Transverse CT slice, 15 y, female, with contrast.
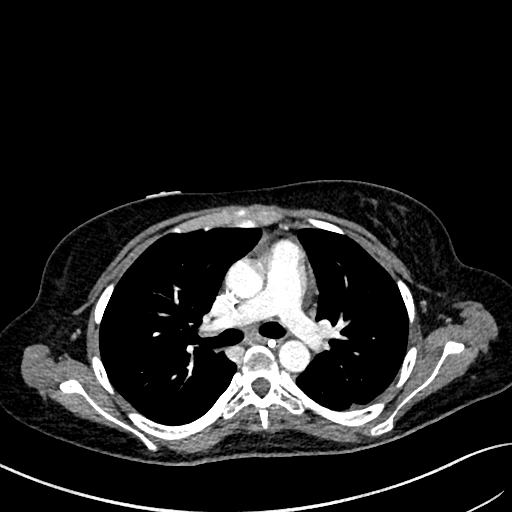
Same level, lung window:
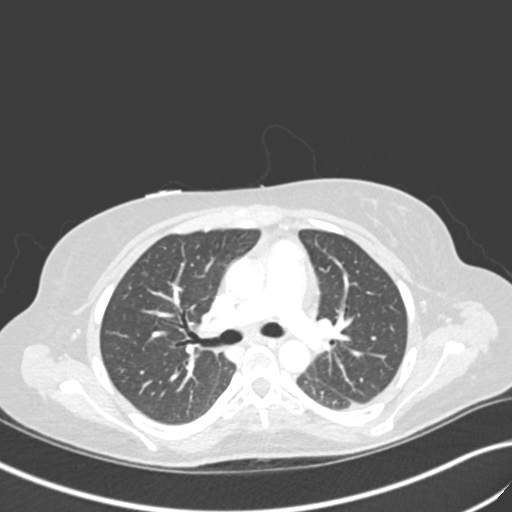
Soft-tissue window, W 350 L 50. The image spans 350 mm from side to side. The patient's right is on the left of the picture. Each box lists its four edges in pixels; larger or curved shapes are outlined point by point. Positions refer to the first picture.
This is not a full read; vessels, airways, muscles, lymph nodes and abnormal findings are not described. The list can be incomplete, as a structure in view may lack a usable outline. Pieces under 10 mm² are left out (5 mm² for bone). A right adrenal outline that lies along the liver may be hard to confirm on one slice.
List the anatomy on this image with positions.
- Right lung: outline (220, 227) (258, 228) (261, 231) (254, 247) (228, 268) (210, 309) (197, 328) (199, 335) (205, 338) (229, 328) (243, 334) (238, 343) (224, 351) (236, 370) (225, 390) (204, 414) (180, 425) (159, 423) (140, 413) (112, 385) (100, 356) (100, 323) (122, 275) (157, 239) (169, 233)
- Spinal canal: outline (260, 377) (267, 379) (270, 382) (270, 386) (267, 393) (262, 397) (254, 392) (251, 385) (251, 383) (254, 380)
- Esophagus: left=261, top=338, right=282, bottom=350
- Left lung: outline (302, 228) (335, 232) (357, 242) (389, 273) (403, 300) (408, 317) (405, 355) (393, 381) (368, 403) (344, 410) (330, 409) (310, 398) (296, 383) (296, 378) (313, 357) (326, 350) (329, 341) (339, 333) (326, 319) (316, 319) (318, 290) (297, 236)
- Left breast: outline (361, 192) (370, 192) (379, 196) (389, 197) (403, 204) (412, 215) (413, 226) (411, 232) (403, 236) (396, 235) (376, 225) (368, 215) (360, 199) (359, 194)
- Bones: outline (71, 379) (74, 379) (82, 387) (87, 396) (104, 412) (133, 430) (142, 434) (155, 447) (153, 449) (149, 448) (145, 442) (133, 431) (105, 417) (82, 394) (77, 392) (63, 392) (60, 388) (60, 384); outline (95, 357) (101, 362) (103, 366) (112, 392) (108, 391) (96, 377) (92, 365) (92, 360); outline (109, 286) (112, 287) (112, 290) (101, 315) (101, 318) (97, 322) (94, 316) (95, 308) (102, 294); outline (274, 362) (280, 374) (283, 371) (288, 374) (308, 398) (323, 408) (334, 412) (349, 412) (375, 404) (383, 406) (374, 418) (352, 426) (328, 419) (303, 403) (300, 413) (293, 413) (280, 404) (271, 403) (261, 408) (267, 411) (267, 426) (264, 427) (259, 411) (261, 408) (249, 403) (230, 417) (225, 418) (222, 412) (199, 431) (177, 439) (165, 439) (148, 433) (130, 418) (130, 414) (138, 414) (163, 426) (189, 424) (202, 417) (214, 405) (230, 385) (234, 375) (243, 374) (244, 366) (249, 371) (269, 370) with a hole (258, 376) (270, 381) (270, 390) (263, 398) (257, 396) (250, 385); left=241, top=221, right=253, bottom=226; outline (255, 345) (263, 346) (268, 349) (272, 354) (273, 359) (259, 351) (253, 353) (245, 362) (243, 360) (245, 353); left=310, top=220, right=342, bottom=232; outline (449, 341) (461, 343) (463, 344) (464, 348) (460, 352) (448, 354) (443, 359) (433, 379) (409, 398) (398, 410) (398, 412) (393, 416) (392, 426) (390, 429) (378, 435) (373, 434) (371, 431) (372, 429) (386, 421) (392, 415) (397, 405) (420, 387) (430, 377) (442, 357) (445, 345); outline (398, 282) (401, 282) (407, 288) (411, 295) (414, 312) (413, 318) (411, 320) (406, 304) (404, 302) (404, 299) (398, 286); outline (412, 348) (415, 348) (416, 350) (414, 364) (405, 381) (399, 386) (398, 382) (400, 380) (405, 357)
- Skin surface: outline (312, 180) (368, 182) (414, 198) (440, 220) (463, 262) (510, 282) (511, 386) (508, 389) (405, 437) (352, 453) (241, 457) (183, 466) (154, 465) (91, 451) (33, 429) (1, 409) (0, 331) (31, 305) (52, 251) (76, 227) (112, 208) (161, 192) (226, 192)